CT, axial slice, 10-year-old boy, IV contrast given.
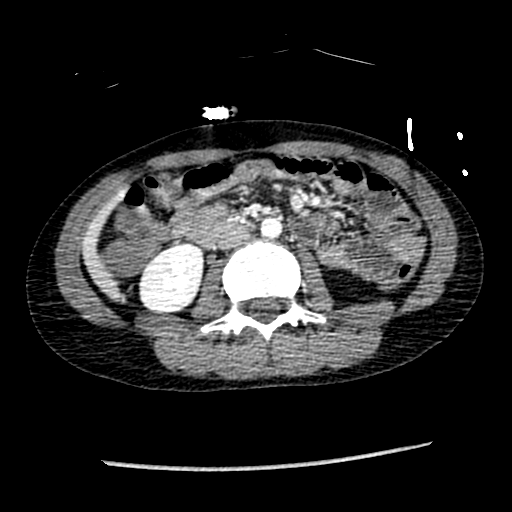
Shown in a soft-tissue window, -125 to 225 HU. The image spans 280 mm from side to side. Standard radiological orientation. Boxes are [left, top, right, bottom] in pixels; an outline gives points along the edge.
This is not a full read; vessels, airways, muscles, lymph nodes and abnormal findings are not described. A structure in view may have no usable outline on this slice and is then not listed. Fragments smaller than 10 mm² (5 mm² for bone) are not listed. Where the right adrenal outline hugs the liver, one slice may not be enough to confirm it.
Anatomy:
Liver: outline 116,197 119,199 119,201 107,215 100,227 96,237 95,248 100,263 119,288 117,299 105,293 96,283 86,267 82,253 84,237 93,219 101,209
Small intestine: outline 278,154 349,159 368,172 385,176 421,221 425,236 424,254 418,259 412,256 400,259 374,280 322,263 312,250 291,234 289,220 322,211 350,228 357,223 355,208 323,189 283,180 252,181 231,189 225,201 244,225 230,228 215,249 206,249 190,241 181,241 170,233 170,215 158,211 140,181 146,173 164,168
Large intestine: outline 133,182 140,184 155,208 165,228 165,238 159,249 135,275 121,277 108,268 104,262 103,251 112,239 116,210; outline 404,258 412,258 419,262 419,265 413,275 407,281 395,288 385,291 379,291 377,289 378,283 391,269
Right kidney: outline 184,243 198,246 202,252 202,273 197,293 188,305 179,310 160,312 149,309 142,302 139,294 142,272 157,254
Skeleton: outline 293,304 307,312 318,314 325,320 323,322 309,320 305,322 299,318 297,320 297,324 294,326 286,321 275,328 268,338 266,338 255,327 247,325 244,326 237,334 231,328 226,333 221,329 210,330 207,332 203,332 201,329 212,321 224,317 233,309 261,324 266,325 271,323 281,314 286,313; outline 255,242 268,242 280,246 296,260 300,283 290,297 254,296 233,302 224,289 222,275 231,257 238,250
Outer skin contour: outline 246,118 316,122 353,130 405,150 440,177 471,216 483,249 481,288 465,318 441,342 404,365 371,377 329,385 209,392 145,389 92,375 58,356 38,333 26,295 30,254 54,210 86,177 122,154 192,126